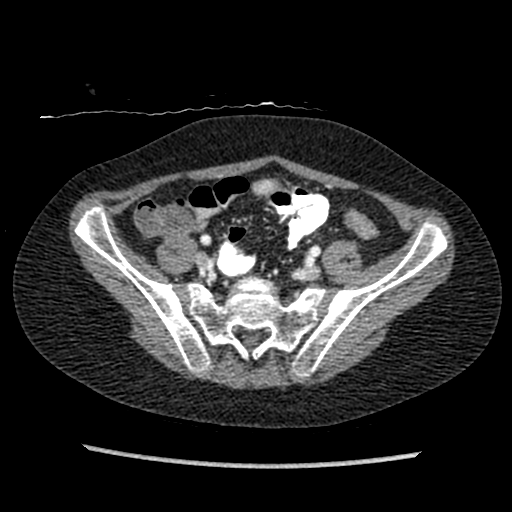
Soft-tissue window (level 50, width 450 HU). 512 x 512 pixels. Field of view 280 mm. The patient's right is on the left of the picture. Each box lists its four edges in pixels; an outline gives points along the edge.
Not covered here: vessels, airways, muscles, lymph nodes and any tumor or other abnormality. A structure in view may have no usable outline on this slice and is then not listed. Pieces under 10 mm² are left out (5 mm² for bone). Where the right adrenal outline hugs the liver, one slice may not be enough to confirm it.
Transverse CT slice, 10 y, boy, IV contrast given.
Structures:
Small bowel: outline (233, 174) (240, 174) (246, 177) (250, 184) (249, 190) (237, 196) (223, 211) (210, 217) (204, 228) (199, 228) (193, 211) (186, 203) (185, 196) (187, 188) (193, 184) (211, 184) (220, 178); left=217, top=224, right=254, bottom=275; outline (270, 177) (284, 178) (325, 196) (328, 201) (329, 212) (325, 221) (317, 229) (303, 236) (291, 249) (288, 249) (288, 218) (279, 215) (264, 196) (256, 197) (252, 188) (254, 181)
Large bowel: left=134, top=197, right=196, bottom=237; left=343, top=209, right=379, bottom=239
Bone: outline (94, 207) (104, 210) (111, 237) (126, 261) (149, 280) (171, 284) (171, 289) (181, 304) (184, 317) (196, 331) (209, 354) (211, 360) (209, 368) (204, 371) (189, 368) (165, 324) (138, 287) (75, 232) (85, 213); outline (236, 278) (265, 280) (268, 283) (265, 291) (275, 296) (283, 308) (306, 291) (316, 288) (325, 291) (317, 304) (312, 306) (317, 311) (316, 319) (312, 319) (312, 309) (300, 315) (295, 309) (289, 312) (280, 309) (276, 315) (273, 322) (277, 330) (275, 340) (278, 342) (281, 338) (281, 341) (288, 345) (296, 339) (294, 335) (296, 332) (311, 324) (291, 350) (270, 346) (259, 356) (255, 358) (253, 356) (253, 351) (271, 336) (272, 331) (268, 326) (253, 329) (237, 323) (231, 327) (232, 335) (247, 352) (246, 358) (232, 343) (213, 344) (208, 339) (196, 316) (203, 320) (207, 331) (213, 336) (219, 334) (225, 336) (228, 333) (227, 323) (231, 319) (226, 312) (217, 313) (209, 302) (207, 305) (194, 306) (191, 313) (188, 285) (196, 284) (211, 294) (213, 302) (222, 308) (234, 293) (231, 286); outline (428, 220) (441, 230) (447, 243) (445, 248) (413, 275) (381, 292) (364, 305) (332, 342) (321, 359) (322, 362) (308, 378) (294, 375) (289, 365) (292, 356) (304, 346) (321, 323) (334, 296) (341, 290) (371, 285) (391, 272) (407, 255) (421, 226)
Body surface (skin): outline (252, 112) (309, 116) (350, 126) (398, 153) (453, 191) (468, 206) (487, 237) (497, 262) (501, 306) (491, 338) (463, 371) (417, 397) (345, 423) (291, 429) (227, 427) (165, 417) (112, 401) (61, 372) (32, 345) (16, 313) (12, 287) (14, 267) (30, 227) (60, 188) (83, 170) (134, 150) (194, 120)